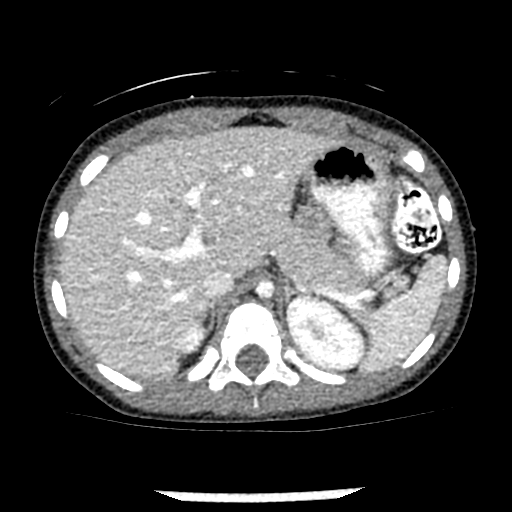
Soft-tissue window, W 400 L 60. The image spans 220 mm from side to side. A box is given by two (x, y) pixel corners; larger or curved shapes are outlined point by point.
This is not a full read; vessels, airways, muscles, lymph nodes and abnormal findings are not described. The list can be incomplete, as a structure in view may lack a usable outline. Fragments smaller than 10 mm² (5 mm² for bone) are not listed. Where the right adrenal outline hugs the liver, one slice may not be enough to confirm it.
Axial CT, 3 y, girl, IV and oral contrast given.
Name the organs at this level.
Liver, right kidney, right adrenal gland, pancreas, left adrenal gland, left kidney, small intestine, stomach, spleen and large intestine.
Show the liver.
Outline (251, 125) (288, 128) (334, 138) (336, 142) (320, 149) (305, 162) (286, 221) (267, 258) (237, 277) (234, 286) (223, 295) (211, 296) (198, 317) (174, 338) (172, 348) (179, 362) (173, 380) (164, 384) (150, 383) (108, 366) (80, 336) (60, 276) (64, 238) (81, 197) (104, 170) (135, 148) (209, 130).
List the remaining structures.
Right kidney: (174, 323)-(206, 355)
Right adrenal gland: (199, 298)-(216, 330)
Pancreas: outline (290, 223) (295, 224) (347, 272) (360, 278) (364, 283) (363, 289) (356, 293) (339, 293) (320, 287) (303, 287) (296, 284) (276, 265) (273, 259) (276, 246); (347, 303)-(377, 325)
Left adrenal gland: (284, 278)-(302, 305)
Left kidney: outline (300, 297) (314, 297) (327, 302) (360, 332) (365, 340) (365, 351) (354, 367) (347, 370) (331, 370) (315, 365) (302, 354) (287, 324) (288, 306) (294, 299)
Small intestine: outline (304, 198) (309, 198) (325, 212) (331, 221) (333, 228) (333, 235) (330, 241) (331, 246) (359, 275) (349, 271) (341, 265) (294, 220) (293, 212) (296, 203)
Stomach: outline (343, 143) (357, 144) (379, 154) (387, 161) (393, 175) (388, 197) (388, 232) (397, 260) (392, 268) (372, 279) (367, 279) (336, 247) (336, 228) (331, 217) (304, 187) (304, 174) (310, 161) (320, 152)
Spleen: outline (437, 254) (447, 257) (447, 274) (439, 306) (426, 335) (398, 364) (376, 372) (357, 372) (369, 345) (365, 326) (370, 317) (405, 292) (422, 266)
Large intestine: (379, 274)-(410, 301); outline (400, 174) (414, 179) (426, 190) (441, 225) (440, 241) (422, 253) (408, 254) (402, 251) (394, 243) (390, 232) (391, 193)
Bones: (52, 281)-(66, 315); (54, 212)-(68, 237); (80, 155)-(107, 185); (98, 364)-(141, 391); outline (243, 304) (261, 306) (271, 314) (281, 341) (282, 361) (299, 378) (295, 384) (288, 385) (274, 379) (261, 384) (254, 382) (269, 363) (267, 353) (256, 343) (244, 345) (234, 360) (236, 367) (251, 381) (249, 385) (229, 381) (216, 391) (211, 389) (209, 380) (220, 362) (219, 359) (203, 377) (193, 381) (188, 378) (189, 372) (202, 360) (208, 348) (221, 351) (220, 343) (229, 316); outline (288, 349) (292, 349) (297, 357) (306, 364) (310, 364) (319, 370) (341, 376) (344, 379) (344, 381) (342, 383) (332, 384) (323, 383) (314, 379) (303, 372) (289, 358) (284, 357) (284, 354); (403, 150)-(423, 171); (403, 334)-(433, 367); (438, 195)-(451, 220); (447, 258)-(459, 287)
Skin surface: outline (276, 94) (329, 96) (374, 108) (407, 125) (441, 157) (464, 197) (475, 239) (475, 287) (461, 335) (441, 364) (412, 390) (389, 401) (337, 415) (278, 423) (211, 424) (154, 421) (119, 413) (90, 393) (64, 368) (54, 354) (40, 321) (34, 293) (34, 249) (49, 192) (81, 143) (102, 125) (121, 115) (191, 96)